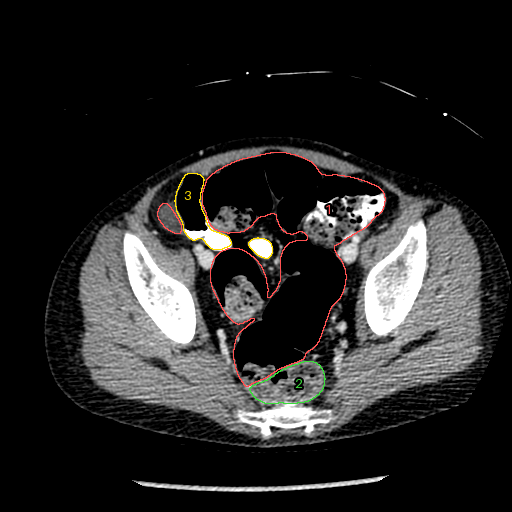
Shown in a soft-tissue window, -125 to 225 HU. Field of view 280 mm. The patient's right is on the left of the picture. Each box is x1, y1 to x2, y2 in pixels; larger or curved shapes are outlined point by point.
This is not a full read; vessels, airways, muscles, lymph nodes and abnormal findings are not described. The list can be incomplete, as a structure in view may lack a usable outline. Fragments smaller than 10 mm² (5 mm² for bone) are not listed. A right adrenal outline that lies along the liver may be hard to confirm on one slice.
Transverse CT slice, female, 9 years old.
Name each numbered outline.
1: large intestine
2: rectum
3: small intestine
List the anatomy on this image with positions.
- Large intestine: outline [162, 203, 167, 203, 178, 218, 181, 224, 180, 233, 174, 233, 168, 230, 163, 226, 158, 219, 157, 211]; outline [270, 152, 301, 156, 311, 161, 322, 174, 367, 181, 383, 191, 385, 201, 382, 211, 366, 227, 334, 246, 345, 268, 345, 285, 340, 298, 329, 311, 317, 344, 303, 359, 245, 386, 235, 368, 233, 349, 238, 333, 254, 319, 237, 324, 226, 315, 211, 286, 212, 261, 227, 248, 246, 251, 261, 265, 269, 297, 280, 280, 282, 250, 289, 242, 305, 240, 307, 236, 301, 231, 293, 234, 283, 231, 273, 213, 259, 217, 244, 231, 227, 233, 214, 229, 202, 205, 202, 191, 206, 179, 216, 170, 236, 160]
- Small intestine: outline [187, 173, 197, 173, 203, 177, 204, 180, 199, 201, 207, 224, 212, 230, 228, 236, 231, 241, 229, 246, 222, 249, 212, 249, 201, 238, 192, 240, 184, 232, 182, 222, 176, 211, 174, 200, 178, 186]; outline [257, 237, 264, 238, 271, 243, 272, 253, 268, 258, 264, 258, 257, 255, 249, 247, 248, 242, 251, 239]
- Rectum: outline [303, 361, 316, 362, 320, 365, 324, 373, 323, 388, 312, 399, 297, 403, 264, 403, 256, 399, 250, 392, 249, 388, 252, 385, 266, 380, 288, 366]
- Bones: outline [126, 234, 137, 237, 155, 264, 165, 274, 183, 284, 190, 293, 196, 323, 194, 334, 188, 342, 180, 343, 169, 338, 138, 301, 130, 284, 125, 262]; outline [287, 403, 294, 404, 293, 406, 295, 408, 308, 408, 314, 412, 308, 416, 307, 418, 309, 420, 321, 419, 327, 421, 315, 423, 309, 432, 305, 430, 305, 425, 287, 428, 270, 425, 268, 427, 270, 433, 265, 435, 262, 433, 259, 426, 242, 421, 238, 415, 242, 413, 247, 414, 249, 412, 260, 413, 267, 410, 280, 408]; outline [419, 222, 424, 226, 426, 235, 426, 266, 420, 288, 403, 320, 385, 334, 377, 334, 371, 329, 365, 314, 364, 290, 367, 277, 372, 268, 397, 247, 408, 228]
- Skin surface: outline [250, 137, 293, 137, 330, 144, 444, 188, 485, 222, 510, 267, 510, 298, 489, 359, 465, 400, 441, 413, 369, 435, 318, 445, 260, 450, 136, 429, 89, 413, 64, 394, 48, 364, 44, 319, 52, 280, 72, 242, 106, 205, 158, 170, 202, 148]